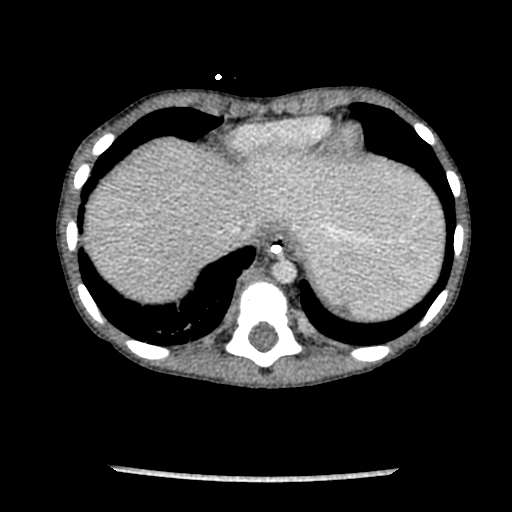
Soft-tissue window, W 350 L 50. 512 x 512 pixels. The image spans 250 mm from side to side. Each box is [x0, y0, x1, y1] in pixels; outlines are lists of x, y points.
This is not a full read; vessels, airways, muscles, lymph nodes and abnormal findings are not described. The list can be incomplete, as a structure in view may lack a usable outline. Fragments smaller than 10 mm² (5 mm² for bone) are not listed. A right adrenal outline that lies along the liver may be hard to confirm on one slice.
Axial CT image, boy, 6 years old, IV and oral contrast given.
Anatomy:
Right lung: outline 246,248 253,250 253,258 234,278 231,298 219,322 205,334 195,339 188,337 182,343 151,343 147,338 138,339 116,326 92,296 80,270 79,254 83,253 100,279 124,300 141,308 172,306 179,312 182,302 196,290 198,279 211,264; outline 167,108 191,108 219,118 220,123 194,139 186,139 171,133 146,139 132,147 98,177 92,188 84,196 84,187 92,177 97,160 140,119. Liver: outline 161,136 193,142 229,157 344,149 362,150 397,161 415,170 439,202 444,220 441,265 411,281 336,306 317,288 296,237 284,226 273,224 206,264 188,291 176,301 166,304 136,301 111,285 88,255 84,245 85,211 91,193 113,168 137,148. The heart is at outline 316,114 345,114 354,118 363,133 361,143 349,146 280,148 236,156 224,153 216,143 217,135 230,128. Vertebral canal at [249, 322, 277, 354]. The esophagus is at [263, 236, 291, 258]. Left lung at outline 359,103 390,110 429,145 453,196 455,218 451,266 442,289 410,327 379,343 349,343 323,333 302,307 302,283 307,283 313,296 329,314 344,322 361,325 391,322 422,302 438,283 446,258 448,223 439,195 415,167 368,147 362,121 352,108. Spleen: outline 436,272 435,281 429,290 417,302 393,317 372,322 359,322 343,310 344,307 354,302 420,280. Bone at [66, 222, 77, 249]; [74, 164, 89, 187]; [78, 285, 102, 322]; [93, 134, 113, 154]; [127, 341, 167, 359]; outline 261,282 271,284 284,297 286,325 300,347 297,352 281,355 267,366 257,364 248,357 231,353 226,348 239,326 238,318 241,312 242,294 249,286 with a hole 259,321 267,321 272,324 279,336 278,342 269,351 263,353 254,348 247,338 251,327; [353, 346, 388, 361]; [415, 124, 434, 143]; outline 444,291 447,294 442,306 425,325 421,325 420,324 423,321 434,301; [447, 171, 459, 195]; [454, 226, 463, 254]. Body surface (skin): outline 322,86 367,88 392,98 431,131 455,167 467,205 469,247 457,294 445,316 408,349 370,371 319,385 287,389 235,387 160,373 135,363 95,333 82,318 72,298 56,244 56,216 64,178 82,141 135,102 160,92 219,90 247,97 271,97.